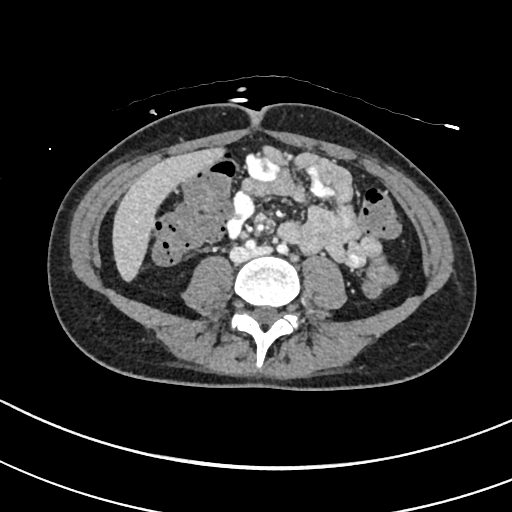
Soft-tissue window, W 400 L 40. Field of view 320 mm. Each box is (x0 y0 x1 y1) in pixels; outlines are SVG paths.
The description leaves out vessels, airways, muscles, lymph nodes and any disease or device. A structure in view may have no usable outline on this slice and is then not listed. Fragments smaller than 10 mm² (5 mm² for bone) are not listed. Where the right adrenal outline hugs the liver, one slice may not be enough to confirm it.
Axial CT, 16 y, girl, with contrast.
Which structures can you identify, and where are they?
Liver at outline M214 147L222 148L223 153L179 182L158 205L139 268L131 280H125L116 265L112 228L118 207L130 187L144 172L164 160Z. The large intestine is at outline M227 151L237 159V169L229 193L231 213L223 237L191 251L175 265L163 267L155 264L150 256L155 237V219L165 212H171L183 200L184 181Z; (358 186 402 239); (362 254 400 298). The small intestine is at outline M263 145L279 150L286 160H292L304 151L323 156L345 168L352 177L357 227L363 235L379 240L382 250L369 256L360 268L337 262L323 248L314 255L302 254L294 244L282 241L275 232L283 221L303 223L308 217L303 203L285 195L258 197L254 201V212L243 225L248 236L240 240L230 239L227 225L233 212V195L242 178L250 175L246 155L257 152Z. The bones are at outline M236 314H245L251 317L257 322L259 328L264 333L268 331L276 321L279 319H284V316L286 315L295 316L297 324L289 333L278 336L268 346L263 357V361L261 365L258 366L256 364L257 345L254 337L250 333L239 330L236 326H232V319Z; outline M261 257L278 258L288 263L295 270L299 290L287 303L277 306L268 304L256 305L245 300L236 292L234 287L240 271L247 263Z. The skin surface is at outline M216 102H236L254 111L282 102H299L332 110L382 138L441 191L461 221L475 267L473 314L463 338L446 359L407 381L362 389L293 391L264 386L193 387L148 381L113 371L89 357L68 336L52 305L46 269L52 225L66 193L99 158L150 121Z.